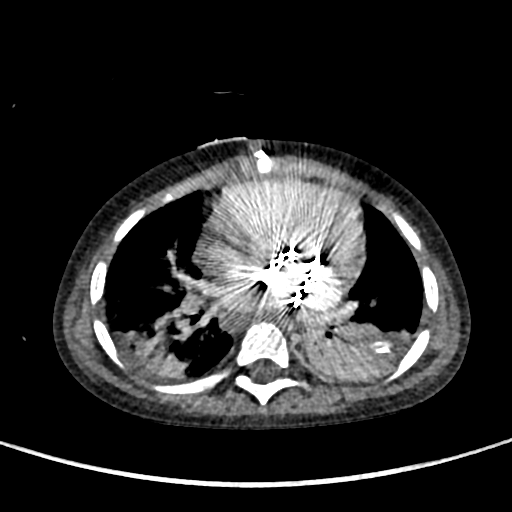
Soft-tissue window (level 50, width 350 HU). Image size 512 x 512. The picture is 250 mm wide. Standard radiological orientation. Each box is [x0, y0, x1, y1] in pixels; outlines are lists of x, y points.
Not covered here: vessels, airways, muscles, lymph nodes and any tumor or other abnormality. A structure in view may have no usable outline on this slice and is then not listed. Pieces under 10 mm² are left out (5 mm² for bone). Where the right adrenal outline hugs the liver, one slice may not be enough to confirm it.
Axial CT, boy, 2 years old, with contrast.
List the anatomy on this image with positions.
- Right lung: outline 195,191 203,195 206,214 192,255 199,277 182,272 176,274 183,296 177,306 160,315 149,329 124,332 114,328 106,313 105,286 118,245 145,216; outline 212,322 216,323 219,328 231,337 232,344 227,353 213,367 201,375 194,376 189,372 187,363 178,357 176,351 193,333 199,329 205,328
- Heart: outline 269,178 288,178 342,190 353,196 359,205 365,245 363,266 342,298 320,318 298,319 228,307 210,290 194,259 196,245 220,194 236,184
- Esophagus: [233, 315, 250, 330]
- Spinal canal: [250, 359, 275, 382]
- Left lung: outline 368,209 377,210 389,221 408,247 417,266 422,289 421,310 413,329 403,327 383,330 373,322 363,321 357,316 360,301 351,295 351,291 368,260 365,217
- Bones: [90, 264, 105, 301]; [94, 322, 116, 359]; [116, 211, 142, 239]; outline 211,376 218,376 218,379 213,384 199,391 190,393 169,393 159,389 163,386 178,386 183,384 189,384; outline 240,376 244,376 254,384 260,385 265,385 276,380 284,379 291,380 293,384 278,389 263,403 250,391 243,388 237,383 237,379; [238, 324, 287, 366]; [395, 217, 419, 247]; outline 422,332 427,332 428,334 427,343 423,351 409,367 404,371 397,373 403,358; [423, 269, 437, 308]
- Skin surface: outline 238,138 299,140 337,148 392,176 428,210 455,259 469,306 469,339 461,364 432,397 404,411 350,423 293,429 206,429 155,423 119,411 93,395 68,370 54,340 54,303 68,259 92,217 116,192 157,164 194,148